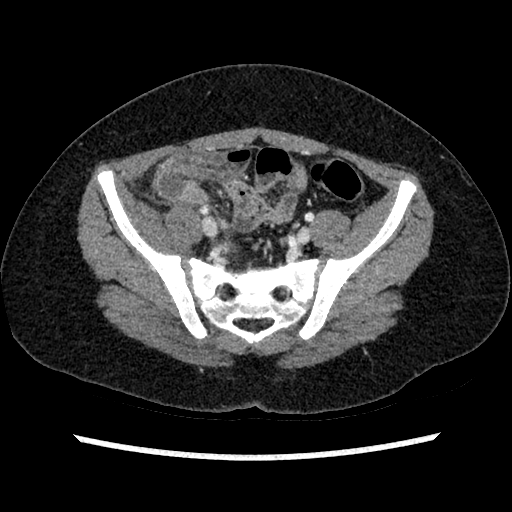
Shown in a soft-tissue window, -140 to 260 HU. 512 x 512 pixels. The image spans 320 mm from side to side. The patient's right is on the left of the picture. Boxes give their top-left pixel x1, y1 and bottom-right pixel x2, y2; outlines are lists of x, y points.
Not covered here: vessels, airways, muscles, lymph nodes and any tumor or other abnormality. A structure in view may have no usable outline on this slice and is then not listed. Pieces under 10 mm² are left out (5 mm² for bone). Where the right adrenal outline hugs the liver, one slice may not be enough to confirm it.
CT, axial slice, 10-year-old girl, IV contrast given.
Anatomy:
- Small intestine: outline [264, 146, 283, 149, 302, 165, 307, 171, 306, 186, 297, 199, 295, 213, 289, 222, 275, 226, 264, 221, 249, 232, 239, 232, 231, 225, 233, 208, 228, 194, 217, 183, 193, 176, 203, 152, 247, 147, 251, 155, 241, 177, 251, 186, 254, 158]
- Large intestine: x1=162 y1=151 x2=200 y2=175; x1=309 y1=156 x2=364 y2=202
- Bones: outline [102, 171, 111, 171, 117, 196, 138, 235, 156, 252, 180, 257, 180, 266, 185, 274, 186, 285, 192, 296, 195, 312, 206, 333, 203, 337, 196, 337, 187, 328, 160, 275, 122, 233, 97, 178]; outline [191, 258, 222, 266, 225, 272, 232, 275, 251, 270, 276, 269, 311, 259, 316, 259, 318, 263, 311, 297, 304, 303, 297, 302, 305, 311, 286, 327, 250, 343, 218, 326, 203, 311, 202, 301, 193, 289, 189, 264] with a hole [225, 282, 238, 291, 233, 300, 225, 302, 215, 294, 215, 288] with a hole [278, 285, 284, 285, 292, 291, 293, 297, 289, 301, 279, 303, 273, 299, 271, 292] with a hole [240, 317, 267, 317, 273, 319, 274, 323, 257, 333, 248, 332, 232, 323]; outline [402, 180, 410, 181, 416, 189, 396, 228, 350, 274, 337, 293, 322, 326, 313, 335, 304, 339, 299, 333, 310, 316, 317, 293, 319, 275, 326, 262, 330, 258, 339, 260, 353, 257, 369, 244, 387, 219]
- Skin surface: outline [245, 63, 296, 66, 352, 84, 420, 126, 459, 162, 490, 206, 510, 253, 510, 298, 499, 322, 478, 346, 429, 369, 384, 399, 344, 411, 314, 415, 254, 409, 219, 413, 173, 409, 52, 370, 21, 346, 12, 331, 1, 297, 1, 251, 23, 205, 49, 168, 83, 132, 133, 98, 192, 72]